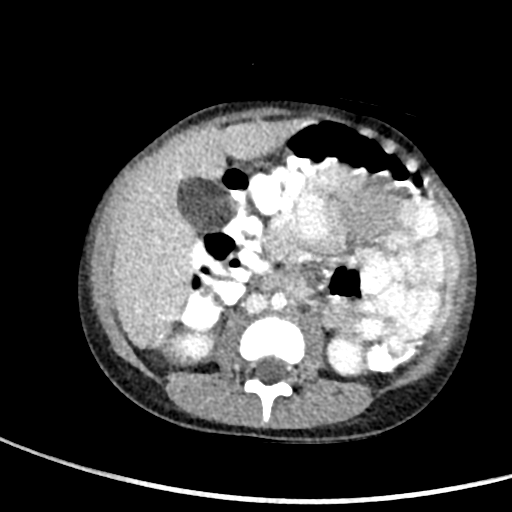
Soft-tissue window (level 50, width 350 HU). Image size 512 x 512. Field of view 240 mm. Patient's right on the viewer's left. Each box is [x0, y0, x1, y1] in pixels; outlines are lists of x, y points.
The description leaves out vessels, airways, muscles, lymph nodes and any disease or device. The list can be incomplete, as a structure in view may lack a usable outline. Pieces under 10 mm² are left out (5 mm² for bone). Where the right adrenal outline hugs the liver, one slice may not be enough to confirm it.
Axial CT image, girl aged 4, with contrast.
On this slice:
The liver is at outline 284,119 301,121 267,153 251,159 227,156 219,174 188,173 173,183 173,211 193,233 187,292 179,317 165,340 150,350 138,348 116,318 107,282 110,231 124,194 156,157 189,136 229,125; area 35.8 cm². The gallbladder is at outline 189,175 202,175 212,178 230,192 235,202 236,212 232,220 224,228 201,231 189,226 178,216 174,206 174,187 180,178; area 6.2 cm². The duodenum is at outline 280,271 286,271 297,274 301,276 312,287 314,293 305,303 301,303 283,289 274,289 270,291 260,289 259,283 265,276; area 2.3 cm². Small bowel: outline 196,238 200,241 204,253 211,260 225,270 228,274 227,275 218,274 206,263 201,263 193,269 192,268; outline 275,166 299,172 306,178 335,167 355,177 383,178 411,196 436,202 451,221 460,259 453,303 442,329 393,348 383,339 361,341 327,326 319,311 323,302 329,299 360,301 366,297 360,266 333,255 295,250 268,272 253,273 264,250 270,219 251,198 253,176 269,173; area 53.4 cm². Large bowel: outline 231,165 244,169 249,176 247,208 262,221 262,250 251,269 245,291 237,302 227,307 212,327 188,327 180,321 180,317 195,270 206,265 217,276 230,274 206,253 202,237 207,233 221,232 237,216 236,199 220,178; outline 318,118 342,120 381,141 423,172 433,196 414,195 383,176 354,175 337,165 309,176 299,168 288,168 283,143 302,124; [324, 262, 363, 299]; [366, 339, 425, 372]; area 32.5 cm². Right kidney at [164, 331, 215, 365]; area 3.1 cm². The left kidney is at [327, 336, 365, 376]; area 2.8 cm². Bone at [240, 316, 304, 363]; outline 253,379 258,380 266,386 271,386 279,382 284,382 291,388 291,393 288,396 278,395 273,399 269,417 266,421 263,418 263,407 261,398 255,392 247,392 244,389 246,382 248,380. Body surface (skin): outline 237,98 315,102 367,114 386,122 424,154 467,218 475,245 477,289 465,347 451,376 433,400 411,419 383,434 339,443 294,444 224,438 182,429 157,418 125,396 103,372 88,345 78,312 77,270 88,222 108,182 132,156 174,123 213,104.